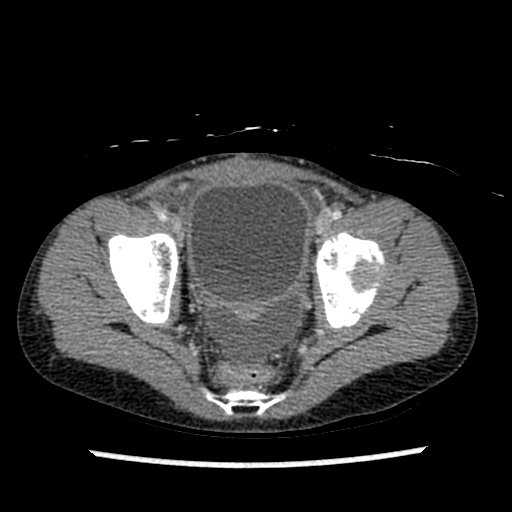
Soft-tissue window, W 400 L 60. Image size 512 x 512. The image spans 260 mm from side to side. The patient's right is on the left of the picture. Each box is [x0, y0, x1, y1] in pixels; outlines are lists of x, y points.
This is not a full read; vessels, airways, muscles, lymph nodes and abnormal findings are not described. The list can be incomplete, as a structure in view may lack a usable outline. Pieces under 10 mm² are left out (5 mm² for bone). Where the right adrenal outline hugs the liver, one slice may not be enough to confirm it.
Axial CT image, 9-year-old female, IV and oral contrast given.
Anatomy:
| Organ or tissue | Where |
|---|---|
| Urinary bladder | outline 258,180 277,181 292,187 309,210 308,243 299,283 289,296 266,306 237,306 212,300 196,288 190,271 187,243 189,202 199,188 209,184 |
| Rectum | [215, 361, 276, 386] |
| Bones | outline 156,233 166,234 173,240 177,256 168,315 161,323 146,322 133,311 114,278 108,245 111,238 120,234 127,237 145,237; outline 234,391 255,391 263,394 267,396 260,400 263,403 269,402 275,397 281,395 283,395 284,397 267,407 259,414 258,411 260,407 258,405 251,405 256,400 255,399 237,399 237,403 230,407 231,413 227,413 221,406 214,401 208,399 206,396 206,393 209,393 214,400 221,402 223,404 227,404 230,400 225,396; outline 342,232 360,240 376,243 383,262 377,261 373,255 371,261 361,257 355,262 353,269 346,272 352,287 358,293 371,288 375,288 375,293 371,303 359,315 355,323 349,326 333,327 326,318 316,262 325,241 333,237 336,239 |
| Skin surface | outline 222,152 265,152 309,160 356,184 401,198 436,221 463,259 477,304 475,340 461,367 438,386 388,411 283,433 218,433 170,425 87,399 44,379 32,367 20,344 17,310 28,268 49,232 71,211 96,196 130,186 187,160 |